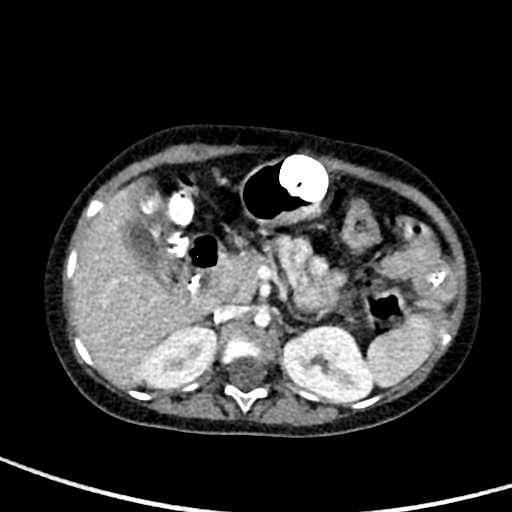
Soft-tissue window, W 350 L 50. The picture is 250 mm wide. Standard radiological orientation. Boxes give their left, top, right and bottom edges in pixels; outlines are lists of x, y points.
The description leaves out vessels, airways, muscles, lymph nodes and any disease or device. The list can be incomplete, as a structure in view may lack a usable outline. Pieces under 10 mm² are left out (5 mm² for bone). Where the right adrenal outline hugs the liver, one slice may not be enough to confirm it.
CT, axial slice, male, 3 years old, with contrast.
Anatomy:
[{"structure": "spinal canal", "location": ["left=229, top=359, right=262, bottom=391"]},
{"structure": "liver", "location": ["outline (147, 177) (151, 180) (137, 202) (139, 217) (129, 219) (123, 227) (133, 255) (158, 284) (197, 297) (207, 292) (221, 298) (222, 302) (201, 319) (172, 330) (150, 349) (130, 369) (135, 386) (127, 389) (98, 372) (78, 336) (73, 319) (73, 284) (78, 255) (94, 218) (117, 194)"], "area": "32.7 cm²"},
{"structure": "gallbladder", "location": ["outline (133, 220) (142, 222) (147, 228) (153, 240) (165, 251) (167, 260) (161, 266) (156, 268) (146, 267) (138, 259) (132, 250) (126, 236) (125, 229) (127, 224)"], "area": "2.9 cm²"},
{"structure": "spleen", "location": ["outline (415, 313) (425, 315) (431, 322) (433, 329) (431, 353) (402, 381) (392, 386) (381, 387) (376, 383) (371, 373) (367, 361) (368, 348) (377, 337) (398, 329)"], "area": "7.8 cm²"},
{"structure": "stomach", "location": ["left=224, top=233, right=237, bottom=250", "outline (291, 153) (307, 154) (325, 167) (332, 184) (329, 205) (315, 217) (285, 226) (272, 226) (250, 219) (240, 199) (241, 182) (256, 167)"], "area": "13.2 cm²"},
{"structure": "pancreas", "location": ["left=208, top=252, right=265, bottom=304"], "area": "4.7 cm²"},
{"structure": "duodenum", "location": ["left=181, top=232, right=227, bottom=294"], "area": "4.6 cm²"},
{"structure": "small intestine", "location": ["outline (283, 233) (309, 237) (313, 249) (323, 255) (331, 268) (344, 268) (347, 271) (357, 294) (355, 306) (349, 315) (342, 319) (311, 318) (297, 315) (292, 310) (288, 280) (269, 246) (271, 238)", "outline (387, 213) (404, 214) (428, 225) (438, 236) (441, 249) (455, 261) (460, 290) (451, 324) (436, 345) (435, 326) (430, 316) (415, 311) (396, 281) (373, 266) (385, 245) (396, 240) (382, 221)"], "area": "25.7 cm²"},
{"structure": "large intestine", "location": ["outline (184, 172) (195, 174) (198, 192) (194, 216) (187, 227) (191, 239) (183, 256) (179, 273) (182, 289) (160, 283) (153, 275) (154, 271) (168, 263) (169, 257) (165, 248) (156, 240) (143, 220) (140, 202) (152, 182) (162, 190) (171, 190) (175, 187) (175, 178)", "left=340, top=197, right=382, bottom=256", "outline (361, 264) (370, 267) (394, 282) (407, 300) (411, 309) (410, 313) (396, 328) (377, 335) (370, 328) (364, 303) (355, 283) (355, 273)"], "area": "19.4 cm²"},
{"structure": "right kidney", "location": ["outline (186, 327) (209, 328) (216, 333) (215, 353) (205, 370) (192, 381) (172, 388) (152, 388) (137, 383) (132, 376) (133, 369) (169, 335)"], "area": "8.6 cm²"},
{"structure": "left kidney", "location": ["outline (321, 326) (340, 328) (355, 341) (371, 377) (371, 388) (364, 397) (334, 403) (300, 386) (288, 374) (283, 355) (285, 344) (305, 331)"], "area": "12.0 cm²"},
{"structure": "bones", "location": ["left=67, top=252, right=76, bottom=276", "left=76, top=339, right=91, bottom=363", "left=88, top=201, right=102, bottom=215", "left=130, top=391, right=149, bottom=399", "left=185, top=384, right=197, bottom=390", "outline (233, 340) (239, 340) (250, 344) (252, 348) (257, 349) (256, 354) (241, 354) (233, 356) (229, 361) (225, 361) (224, 358) (226, 355) (228, 344)", "outline (229, 385) (233, 386) (244, 394) (247, 394) (258, 388) (264, 389) (266, 391) (266, 394) (263, 397) (256, 397) (247, 409) (244, 410) (238, 401) (231, 394) (227, 394) (225, 392) (226, 387)", "left=300, top=391, right=317, bottom=399", "left=354, top=397, right=377, bottom=408", "left=443, top=334, right=449, bottom=343"]},
{"structure": "skin surface", "location": ["outline (197, 123) (277, 127) (374, 146) (408, 161) (436, 185) (471, 238) (479, 262) (482, 290) (479, 325) (471, 349) (458, 371) (443, 387) (417, 407) (391, 421) (359, 431) (322, 437) (211, 435) (147, 427) (118, 419) (84, 397) (62, 367) (44, 318) (44, 275) (56, 232) (81, 190) (117, 154) (159, 130)"]}]